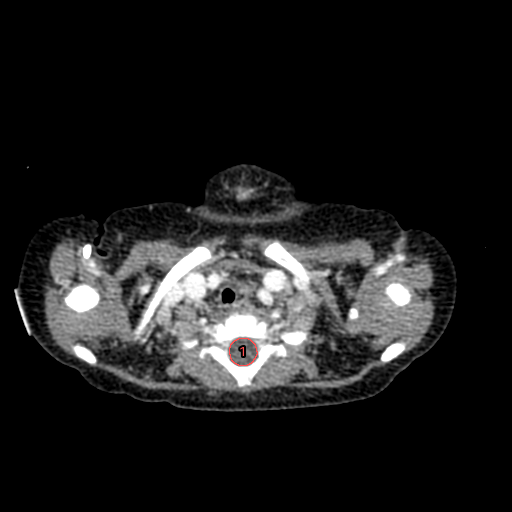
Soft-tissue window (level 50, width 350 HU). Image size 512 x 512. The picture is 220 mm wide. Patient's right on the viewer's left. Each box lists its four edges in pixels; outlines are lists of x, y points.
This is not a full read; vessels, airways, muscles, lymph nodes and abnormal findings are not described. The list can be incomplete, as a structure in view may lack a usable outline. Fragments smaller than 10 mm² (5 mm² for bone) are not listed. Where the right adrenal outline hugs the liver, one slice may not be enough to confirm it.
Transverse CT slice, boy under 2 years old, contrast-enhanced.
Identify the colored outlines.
1: spinal canal
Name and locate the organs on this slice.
Spinal canal: left=229, top=338, right=257, bottom=365
Esophagus: left=232, top=300, right=252, bottom=310
Bones: left=65, top=285, right=98, bottom=312; left=74, top=346, right=95, bottom=363; outline (198, 247) (206, 248) (210, 253) (210, 257) (193, 267) (169, 288) (168, 292) (154, 308) (148, 321) (137, 332) (150, 303) (167, 274) (182, 258); left=187, top=342, right=195, bottom=347; outline (267, 344) (273, 346) (283, 346) (285, 350) (285, 355) (278, 355) (275, 351) (271, 353) (249, 380) (249, 383) (243, 385) (239, 385) (236, 378) (210, 353) (206, 352) (202, 357) (200, 356) (200, 353) (204, 348) (207, 349) (212, 346) (215, 346) (225, 351) (228, 359) (234, 365) (244, 367) (251, 365) (259, 357) (260, 346); left=213, top=314, right=266, bottom=342; outline (275, 242) (278, 243) (292, 256) (306, 272) (308, 279) (305, 284) (305, 287) (300, 288) (294, 281) (296, 275) (293, 272) (265, 254) (266, 248); left=282, top=332, right=305, bottom=344; left=381, top=343, right=404, bottom=361; left=386, top=284, right=410, bottom=305
Skin surface: outline (239, 164) (274, 171) (318, 198) (380, 210) (435, 237) (448, 252) (456, 275) (453, 310) (436, 342) (382, 390) (357, 401) (296, 409) (220, 412) (143, 401) (102, 390) (54, 358) (32, 337) (20, 315) (16, 285) (26, 247) (41, 226) (63, 216) (102, 217) (141, 204) (190, 200) (218, 172)